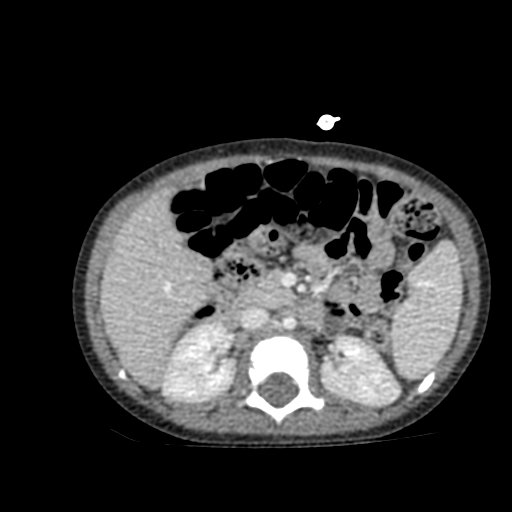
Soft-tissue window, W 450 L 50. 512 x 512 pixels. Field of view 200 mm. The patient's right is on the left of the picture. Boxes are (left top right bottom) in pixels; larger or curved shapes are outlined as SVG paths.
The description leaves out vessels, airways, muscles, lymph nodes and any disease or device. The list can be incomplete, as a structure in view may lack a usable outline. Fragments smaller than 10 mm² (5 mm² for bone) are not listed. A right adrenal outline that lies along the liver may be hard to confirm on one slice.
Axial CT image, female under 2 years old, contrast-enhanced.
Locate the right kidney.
Outline M203 324H218L225 329L226 340L221 350L226 357L236 359L233 380L224 393L209 401L188 403L168 399L162 393V385L172 351L186 333Z.
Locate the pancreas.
At (259 274 291 296).
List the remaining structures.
- Liver: outline M169 186L174 190L167 200V211L182 244L210 263L211 287L208 297L193 308L177 332L160 384L151 390L131 374L110 340L102 320L100 292L106 258L119 228L141 201Z
- Large intestine: outline M276 158H300L322 169L342 168L356 175L397 182L422 194L436 206L445 231L431 242L422 257L407 264L404 260L406 243L376 212L368 215L355 212L338 232L287 227L285 244L275 257L256 254L262 265L258 277L248 285L224 291L214 279L212 261L192 249L181 236L172 216L171 200L182 190L201 189L204 174L211 170Z; (194 301 219 321); (362 318 388 354)
- Gallbladder: (179 176 202 186)
- Duodenum: outline M254 289L259 290L268 296L280 298L283 302L280 307L273 310L265 308L260 305L247 303L241 307L236 315L230 318L228 316V308L234 299L241 293Z; (300 302 323 327)
- Spinal canal: (262 376 294 406)
- Small intestine: outline M373 215L387 224L397 242V259L405 268L403 293L388 318L381 315L361 317L352 330L329 337L320 330L326 316L321 294L333 282H346L348 274L339 266L322 274L310 272L295 257V238L298 235L338 234L354 216L366 218Z
- Left kidney: outline M343 335L354 336L365 341L378 354L399 386V395L392 403L380 407L363 405L336 395L323 386L320 379L321 364L329 362L338 366L344 361L343 355L335 348L336 339Z
- Spleen: outline M446 238L456 248L461 270L459 321L440 360L421 377L408 381L398 373L394 364L390 337L392 320L406 296L411 269Z
- Bones: outline M269 338L273 340H295L302 346L307 357L308 389L315 398L323 400L320 409L317 410L310 406L298 407L277 421L270 414L258 407L249 405L245 401L254 390L249 375V369L253 366L250 358L251 353L260 341Z with a hole M275 371L288 373L300 389L297 396L282 408L271 406L254 389L259 382Z; (418 372 434 392)
- Skin surface: outline M258 137L340 141L395 154L422 166L448 184L467 203L479 223L491 274L489 316L479 348L456 385L433 410L384 441L321 448L194 447L143 423L119 406L98 383L82 355L72 318V279L84 235L103 203L132 177L170 156L211 144Z